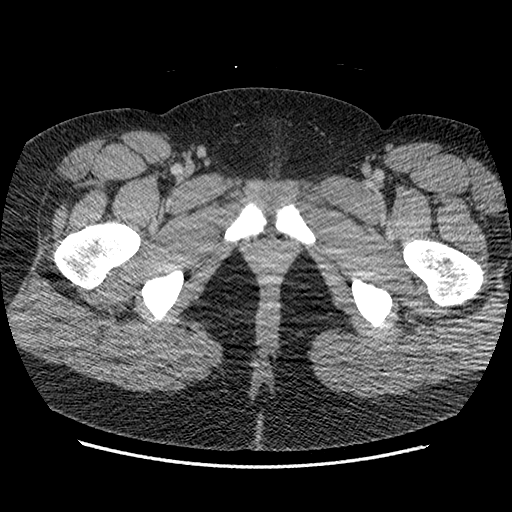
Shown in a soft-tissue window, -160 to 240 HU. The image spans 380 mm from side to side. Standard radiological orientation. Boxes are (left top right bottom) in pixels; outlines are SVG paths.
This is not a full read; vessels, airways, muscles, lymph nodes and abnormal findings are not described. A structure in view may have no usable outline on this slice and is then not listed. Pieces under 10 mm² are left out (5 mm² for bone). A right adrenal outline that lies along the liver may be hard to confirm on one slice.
Axial CT image, girl aged 14, with intravenous and oral contrast.
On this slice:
Right proximal femur: outline M102 224H118L130 228L137 234L139 244L131 258L112 268L98 285L86 289L74 283L58 269L53 253L57 245L70 234L89 226Z. The left proximal femur is at outline M413 240L440 243L471 258L482 270V284L476 294L454 305H439L432 300L427 285L403 257L404 248Z. Other bones: outline M174 270H179L183 275L181 289L175 302L165 315L162 318H156L143 302V296L141 294L142 288L147 281L154 278L166 276Z; outline M248 204L255 205L261 211L262 216L266 222L263 225L262 230L256 234H251L246 237H240L234 241L227 240L225 237L226 230L239 217L242 210Z; outline M291 204L298 211L304 223L314 235L315 239L312 243L302 242L295 237L279 230L276 227L278 211L285 206Z; outline M354 280H359L366 284L372 285L375 288L384 290L389 294L392 300V305L389 312L394 315L388 314L384 318L381 326L374 327L359 311L356 303L353 300L354 297L352 293V284Z. Skin surface: outline M234 88H281L322 94L356 106L381 124L411 114L439 116L471 126L482 138L510 217V294L489 359L464 403L448 419L393 439L332 451L216 452L155 445L94 429L55 411L39 391L14 339L1 293V218L26 145L40 132L84 114L118 108L163 112L198 96Z.